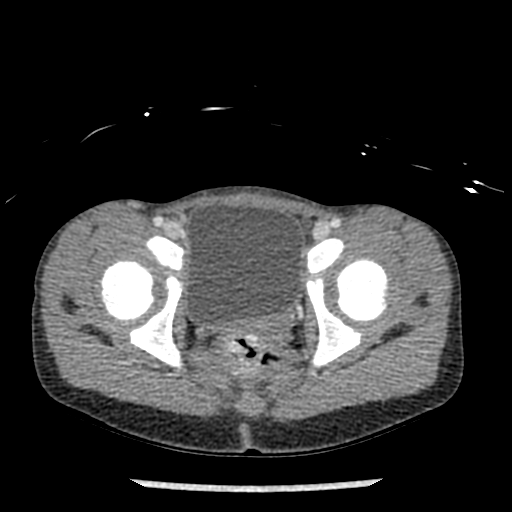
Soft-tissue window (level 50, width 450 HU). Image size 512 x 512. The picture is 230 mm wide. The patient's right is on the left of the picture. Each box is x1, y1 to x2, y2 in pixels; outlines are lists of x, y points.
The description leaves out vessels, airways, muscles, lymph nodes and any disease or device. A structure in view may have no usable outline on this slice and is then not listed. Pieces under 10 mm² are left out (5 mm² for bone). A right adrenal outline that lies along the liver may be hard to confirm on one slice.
CT, axial slice, girl aged 6, with intravenous and oral contrast.
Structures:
[{"structure": "right femoral head", "location": ["x1=103 y1=262 x2=152 y2=316"]},
{"structure": "urinary bladder", "location": ["outline [202, 204, 271, 207, 298, 221, 304, 233, 304, 269, 299, 293, 292, 304, 273, 315, 246, 317, 227, 323, 203, 323, 191, 315, 186, 301, 190, 261, 187, 222, 189, 213]"]},
{"structure": "rectum", "location": ["x1=221 y1=332 x2=280 y2=369"]},
{"structure": "left femoral head", "location": ["x1=339 y1=261 x2=385 y2=319"]},
{"structure": "other bones", "location": ["outline [170, 275, 175, 277, 180, 283, 181, 288, 171, 324, 172, 342, 179, 352, 180, 364, 178, 366, 162, 361, 144, 349, 134, 345, 130, 340, 130, 332, 132, 330, 145, 324, 164, 308, 168, 297, 166, 280]", "x1=147 y1=236 x2=183 y2=269", "outline [318, 278, 320, 278, 323, 283, 323, 302, 326, 309, 345, 325, 361, 335, 360, 342, 357, 345, 321, 365, 316, 365, 313, 362, 318, 349, 317, 346, 320, 334, 316, 314, 306, 285, 308, 280, 314, 282]", "x1=307 y1=238 x2=344 y2=274"]},
{"structure": "skin surface", "location": ["outline [234, 185, 274, 188, 327, 204, 388, 206, 436, 230, 451, 249, 460, 278, 463, 367, 452, 395, 431, 411, 362, 441, 330, 451, 289, 457, 258, 454, 214, 456, 158, 447, 125, 436, 53, 398, 42, 385, 34, 365, 31, 314, 38, 263, 55, 233, 79, 213, 104, 202, 123, 199, 165, 201, 208, 188]"]}]